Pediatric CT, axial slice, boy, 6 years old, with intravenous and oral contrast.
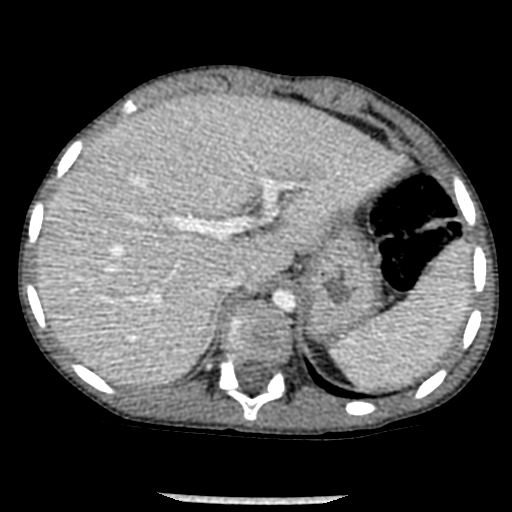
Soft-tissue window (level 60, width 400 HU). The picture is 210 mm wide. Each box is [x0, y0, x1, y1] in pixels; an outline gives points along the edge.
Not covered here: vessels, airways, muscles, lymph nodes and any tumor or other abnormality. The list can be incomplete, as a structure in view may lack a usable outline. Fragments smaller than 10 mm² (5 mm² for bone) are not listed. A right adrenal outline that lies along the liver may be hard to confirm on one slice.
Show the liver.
Outline 200,94 266,98 311,108 395,150 408,158 410,165 337,217 311,250 296,255 274,279 221,293 205,322 197,356 186,372 156,387 122,385 81,362 60,340 47,317 38,283 38,253 44,222 70,171 104,134 144,110.
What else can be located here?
Spinal canal: [236, 360, 271, 390]
Spleen: outline 460,242 466,242 470,251 468,300 457,333 440,359 424,375 401,387 369,390 353,384 333,361 328,347 406,299 438,258
Stomach: outline 347,218 360,227 375,257 380,278 379,300 368,317 328,341 317,343 310,337 307,327 309,301 304,276 328,232
Large intestine: outline 417,169 433,172 444,183 461,218 464,234 435,256 412,290 398,293 389,288 382,278 365,215 369,203 382,189
Right adrenal gland: outline 220,298 223,298 223,301 217,316 213,338 206,349 201,353 202,347 210,327 213,313
Bones: [27, 285, 45, 327]; [29, 204, 43, 242]; [58, 141, 81, 177]; [73, 365, 112, 393]; [124, 100, 135, 112]; outline 230,360 237,381 237,386 235,390 250,399 266,393 268,391 267,388 269,383 277,374 280,374 282,377 284,388 281,395 263,403 258,408 254,419 247,419 244,416 244,408 241,403 228,393 227,389 220,387 220,380 222,375 221,365; [232, 319, 240, 333]; [346, 401, 374, 415]; [416, 370, 445, 398]; [454, 178, 475, 224]; [463, 310, 481, 347]; [473, 247, 486, 291]
Skin surface: outline 211,64 243,65 289,74 330,75 355,81 418,117 459,163 481,202 493,235 499,276 499,307 493,338 483,361 470,380 446,402 426,413 386,426 308,438 278,439 238,432 186,430 139,423 111,413 73,386 42,353 28,329 20,305 17,264 24,220 46,172 65,145 85,125 133,88 168,72